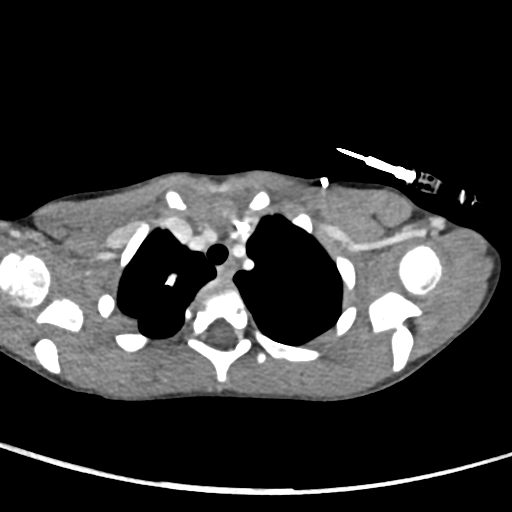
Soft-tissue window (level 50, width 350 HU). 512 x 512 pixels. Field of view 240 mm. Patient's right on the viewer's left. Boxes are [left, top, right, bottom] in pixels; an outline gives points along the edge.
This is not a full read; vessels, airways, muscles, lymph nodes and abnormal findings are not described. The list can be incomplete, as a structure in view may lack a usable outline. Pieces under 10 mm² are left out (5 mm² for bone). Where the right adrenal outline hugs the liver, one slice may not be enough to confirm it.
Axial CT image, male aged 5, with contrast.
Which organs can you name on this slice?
Right lung, spinal canal, esophagus and left lung.
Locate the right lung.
Outline 158,230 168,232 189,252 202,255 215,273 195,290 183,309 181,324 169,335 154,337 141,331 140,317 127,313 120,306 119,297 124,273 140,247 with a hole 171,271 176,271 179,277 170,290 161,284.
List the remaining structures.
Spinal canal: [206, 319, 235, 349]
Esophagus: [219, 259, 236, 278]
Left lung: outline 275,216 310,236 335,267 339,277 337,318 327,328 300,343 285,343 267,335 256,322 238,286 238,274 251,272 256,266 248,254 248,241 264,219
Bones: [0, 254, 49, 305]; [34, 339, 59, 372]; [37, 299, 82, 331]; [98, 295, 113, 317]; [116, 334, 145, 351]; [121, 224, 148, 265]; [166, 192, 185, 209]; outline 190,340 196,340 221,352 233,351 241,340 248,340 249,348 238,356 228,366 225,372 225,378 221,381 218,378 214,364 207,357 193,348 188,343; outline 228,292 234,292 243,304 246,310 245,325 241,328 237,328 224,317 219,316 211,321 202,331 197,333 194,329 194,322 198,313 206,309 207,302 210,299; [250, 192, 269, 209]; outline 257,334 260,334 279,344 311,350 315,352 317,355 313,359 303,361 294,361 284,357 275,357 261,344 257,338; [293, 214, 311, 231]; [337, 258, 355, 288]; [337, 308, 355, 334]; outline 389,292 398,294 415,305 420,311 418,315 409,316 402,322 402,325 411,334 413,342 404,365 398,370 394,369 394,355 392,350 392,337 396,329 390,327 375,331 370,318 370,306; [400, 246, 441, 293]
Skin surface: outline 245,170 376,181 399,186 428,209 476,231 489,241 500,262 499,278 491,299 465,331 404,379 368,395 338,401 237,397 116,401 64,388 1,355 1,218 21,216 69,194 123,186 170,172 228,173